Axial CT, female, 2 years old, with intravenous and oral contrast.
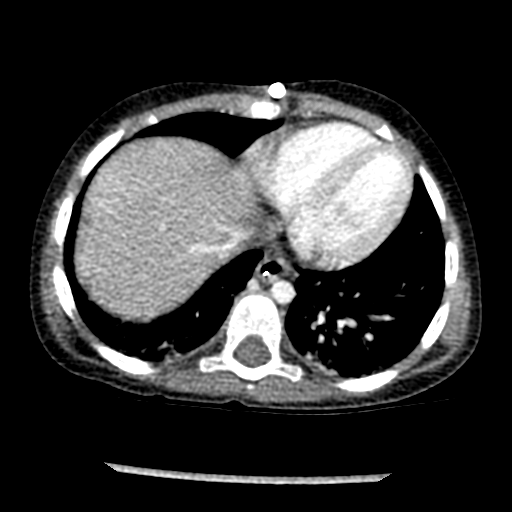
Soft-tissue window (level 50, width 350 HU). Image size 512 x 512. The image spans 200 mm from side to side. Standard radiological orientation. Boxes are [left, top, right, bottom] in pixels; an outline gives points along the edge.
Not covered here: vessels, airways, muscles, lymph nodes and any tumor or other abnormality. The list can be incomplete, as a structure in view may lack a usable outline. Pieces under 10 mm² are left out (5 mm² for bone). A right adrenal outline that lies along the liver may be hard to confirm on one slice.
Anatomy:
[{"structure": "right lung", "location": ["outline 76,205 79,213 71,250 75,283 89,302 119,324 139,327 159,322 186,304 217,272 243,253 258,250 262,255 243,288 230,294 231,304 224,319 203,342 189,349 179,349 173,338 166,338 154,345 150,352 146,346 137,351 113,346 99,337 84,320 68,278 66,236", "outline 197,112 227,114 251,120 268,120 277,122 278,125 262,133 241,151 234,154 227,153 216,145 196,137 180,134 145,135 142,133 145,129 170,118"]},
{"structure": "liver", "location": ["outline 158,136 197,140 231,157 253,183 257,214 245,248 214,271 183,303 151,319 129,321 105,311 82,287 75,267 76,231 86,190 101,165 124,145"]},
{"structure": "spinal canal", "location": ["[232, 336, 270, 366]"]},
{"structure": "heart", "location": ["outline 320,120 341,120 361,126 402,150 414,170 408,205 391,233 362,260 329,271 311,269 296,260 283,220 262,191 256,162 263,150 284,132"]},
{"structure": "esophagus", "location": ["[257, 257, 285, 281]"]},
{"structure": "left lung", "location": ["outline 417,178 437,215 443,241 443,287 439,303 417,342 403,356 377,362 368,371 353,366 342,372 334,356 325,350 337,348 337,338 352,330 356,334 355,341 369,352 369,345 375,339 373,325 392,322 396,317 388,311 369,311 360,318 346,312 336,317 330,326 327,318 332,305 328,303 315,311 309,323 314,335 313,347 306,343 296,345 286,329 286,317 298,295 296,281 307,270 339,272 371,256 398,228 410,209"]},
{"structure": "skeleton", "location": ["[53, 267, 73, 315]", "[54, 197, 72, 244]", "outline 120,130 122,131 122,134 117,142 85,174 81,174 80,171 84,166 84,163 88,155 103,140 117,133", "outline 100,347 105,347 124,356 135,358 144,363 151,371 146,374 135,374 126,371 106,358 100,352", "outline 248,295 262,295 269,298 275,306 280,323 278,357 282,364 290,364 300,370 298,379 294,381 285,375 274,373 268,373 259,379 249,379 239,376 229,368 218,368 211,371 203,371 200,368 202,358 219,357 223,353 228,341 227,331 230,318 236,305 with a hole 248,333 259,333 272,353 272,359 265,365 247,368 232,358 232,350", "[250, 101, 279, 118]", "[340, 372, 395, 391]", "[376, 125, 391, 139]", "outline 421,168 424,169 435,184 444,206 444,218 442,218 438,214 424,182 424,178 419,171", "[422, 303, 448, 347]", "[445, 243, 458, 284]"]},
{"structure": "outer skin contour", "location": ["outline 294,80 341,80 383,94 406,109 441,151 469,215 481,278 481,327 477,342 465,362 444,381 418,395 375,409 327,415 282,415 236,405 192,405 146,397 85,379 59,365 44,348 34,326 28,270 34,226 46,189 80,133 120,100 162,84 268,84"]}]